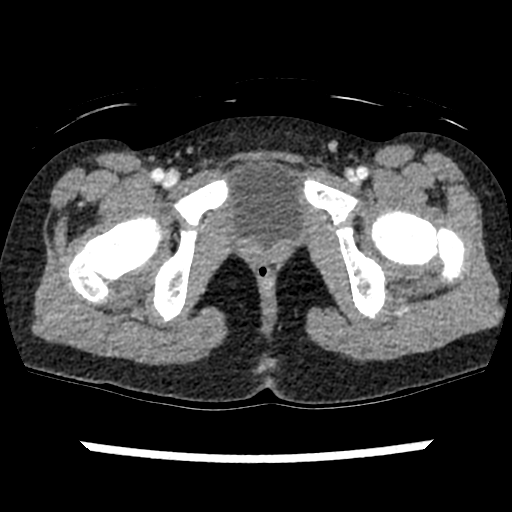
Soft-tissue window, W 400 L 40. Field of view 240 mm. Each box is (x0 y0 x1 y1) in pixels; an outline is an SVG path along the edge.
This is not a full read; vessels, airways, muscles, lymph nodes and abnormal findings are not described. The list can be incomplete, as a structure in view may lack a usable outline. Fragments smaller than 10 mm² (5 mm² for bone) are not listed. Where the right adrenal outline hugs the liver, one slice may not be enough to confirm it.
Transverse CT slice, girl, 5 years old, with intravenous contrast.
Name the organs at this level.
Right proximal femur, urinary bladder and left proximal femur.
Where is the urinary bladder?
Outline M248 162L282 164L301 176L308 213V230L301 245L284 242L268 249L251 251L235 241L228 171L232 166Z.
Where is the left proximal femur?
Outline M395 211L424 218L438 231L442 227L447 228L461 239L464 245L463 259L457 279L453 283L447 284L439 277L444 266L439 253L423 263L409 264L396 261L376 248L371 239L374 220L382 214Z.
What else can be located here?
Right proximal femur: outline M143 214L151 217L159 229L160 239L155 253L135 269L115 279L104 278L109 291L106 301L94 303L86 299L74 287L68 269L80 249L90 239Z
Other bones: outline M189 230H194L196 235L188 275L186 297L180 312L172 318L165 320L154 305L155 278L164 263L178 250L182 231L187 232Z; outline M218 180H223L227 188V195L223 202L216 208L207 209L203 212L196 225L188 223L177 210L175 205L181 199L196 190Z; outline M309 179L336 189L351 196L357 201L343 221L335 224L331 214L327 210L323 208H317L308 201L305 196L304 188L305 182Z; outline M346 227L352 230V237L356 248L366 257L372 259L383 272L385 297L382 306L373 317L363 314L353 301L348 271L336 233L337 230Z
Outer skin contour: outline M262 115L301 118L372 139L408 132L441 134L463 144L486 165L510 210L511 272L510 302L493 348L482 367L466 377L441 385L330 406L303 405L270 395L229 403L181 401L116 387L71 383L30 367L18 348L1 301L0 254L1 240L20 199L39 170L62 150L87 140L111 139L133 146H150L217 120Z